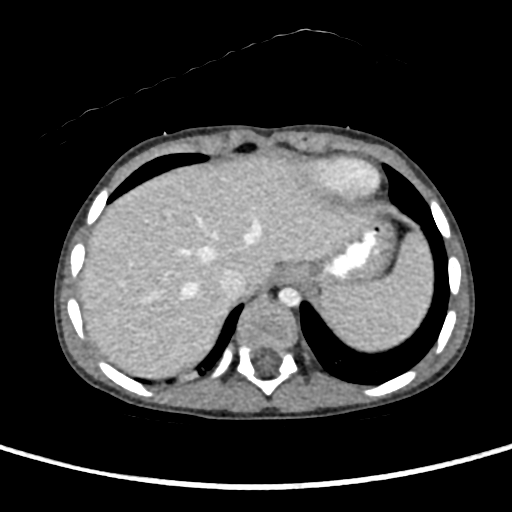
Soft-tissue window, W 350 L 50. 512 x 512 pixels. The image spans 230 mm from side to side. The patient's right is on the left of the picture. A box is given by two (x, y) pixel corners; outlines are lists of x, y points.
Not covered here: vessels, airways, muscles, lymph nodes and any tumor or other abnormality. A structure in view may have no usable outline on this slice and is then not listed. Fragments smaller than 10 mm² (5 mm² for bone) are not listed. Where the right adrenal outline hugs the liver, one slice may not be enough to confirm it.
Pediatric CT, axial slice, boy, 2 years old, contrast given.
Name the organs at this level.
Spinal canal, right lung, left lung, heart, esophagus, liver, spleen and stomach.
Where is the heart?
Outline (330, 155) (356, 156) (372, 164) (378, 171) (381, 181) (375, 198) (368, 203) (356, 206) (332, 205) (305, 190) (290, 172) (290, 165) (296, 160).
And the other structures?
Spinal canal: outline (262, 346) (271, 346) (275, 348) (280, 355) (280, 364) (278, 368) (273, 372) (261, 372) (257, 370) (253, 364) (253, 355) (255, 351)
Right lung: outline (172, 154) (200, 155) (203, 156) (204, 159) (193, 163) (187, 163) (171, 167) (165, 171) (162, 171) (145, 179) (126, 191) (114, 196) (117, 189) (138, 169) (157, 158) (169, 156); outline (238, 308) (239, 310) (237, 318) (235, 320) (233, 330) (229, 339) (214, 362) (208, 367) (205, 366) (203, 363) (216, 346) (226, 324) (226, 321) (229, 316)
Left lung: outline (386, 167) (402, 176) (429, 209) (447, 261) (447, 305) (437, 336) (415, 363) (384, 381) (363, 383) (344, 379) (324, 367) (304, 335) (301, 308) (307, 304) (340, 343) (357, 354) (370, 357) (396, 350) (422, 326) (436, 291) (434, 254) (421, 224) (390, 197)
Esophagus: outline (301, 263) (310, 264) (311, 273) (309, 278) (302, 281) (291, 283) (283, 283) (277, 279) (277, 274) (281, 269)
Liver: outline (257, 156) (286, 159) (292, 180) (306, 194) (328, 206) (338, 209) (373, 208) (376, 214) (325, 255) (310, 260) (278, 261) (266, 277) (252, 287) (246, 286) (245, 277) (237, 269) (224, 269) (219, 276) (219, 286) (230, 303) (210, 348) (189, 368) (174, 375) (148, 377) (130, 373) (111, 363) (94, 343) (82, 306) (86, 248) (102, 216) (132, 191) (167, 174)
Spleen: outline (409, 232) (417, 232) (423, 237) (431, 258) (433, 283) (427, 309) (415, 329) (399, 343) (378, 351) (356, 349) (338, 335) (326, 315) (320, 301) (322, 286) (369, 282) (386, 277)
Stomach: outline (375, 218) (388, 220) (396, 233) (394, 252) (387, 267) (375, 277) (364, 280) (328, 282) (315, 279) (316, 265) (362, 226)
Bones: (67, 300)-(82, 337); (71, 244)-(84, 275); (88, 191)-(107, 223); outline (101, 363) (107, 364) (118, 372) (137, 382) (151, 394) (142, 395) (116, 383) (104, 373) (100, 366); (214, 350)-(231, 376); outline (243, 347) (248, 349) (249, 360) (254, 371) (253, 376) (258, 380) (270, 381) (276, 379) (281, 374) (279, 369) (286, 355) (291, 356) (296, 369) (283, 379) (270, 393) (267, 394) (261, 387) (238, 370) (238, 366) (240, 364) (240, 350); (366, 372)-(414, 395); (431, 202)-(449, 237); (437, 311)-(455, 352); (448, 258)-(460, 293)
Skin surface: outline (230, 124) (266, 127) (323, 124) (360, 130) (395, 146) (423, 173) (459, 230) (473, 282) (473, 324) (469, 339) (457, 362) (443, 377) (399, 401) (352, 413) (309, 419) (226, 421) (136, 407) (94, 387) (74, 370) (62, 350) (56, 331) (54, 284) (62, 245) (80, 207) (108, 170) (138, 144) (189, 128)